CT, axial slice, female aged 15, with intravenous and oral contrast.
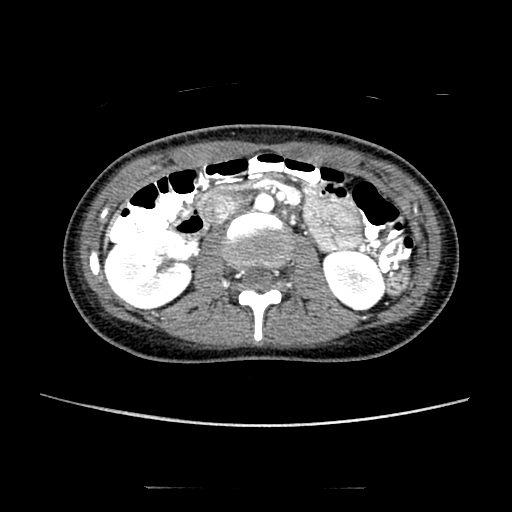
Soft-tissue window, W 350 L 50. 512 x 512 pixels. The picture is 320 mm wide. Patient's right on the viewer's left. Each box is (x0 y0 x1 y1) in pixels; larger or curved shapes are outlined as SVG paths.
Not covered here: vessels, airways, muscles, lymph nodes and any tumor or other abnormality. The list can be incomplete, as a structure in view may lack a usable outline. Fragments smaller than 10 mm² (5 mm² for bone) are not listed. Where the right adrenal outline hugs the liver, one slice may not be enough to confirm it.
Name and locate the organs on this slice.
| Label | Position |
|---|---|
| Liver | outline M122 203L123 204L111 225L104 245L108 224L112 216Z |
| Duodenum | outline M249 180H257V182L249 187L218 191L209 195L206 198L203 205L202 213L207 226V230L202 235L191 238L170 227L172 224L184 217L190 211L194 203V198L204 193L209 187Z |
| Small bowel | outline M327 183L338 184L347 190L359 215L363 239L373 256L349 248L331 249L323 252L316 246L301 211L306 198L303 185L306 184L314 188Z |
| Large bowel | outline M262 151L359 174L380 186L402 212L415 236L416 254L408 290L398 298L388 294L378 256L364 236L362 217L352 193L346 185L336 181L312 184L294 175L276 173L209 183L192 196L187 209L165 227L141 230L115 242L110 241L112 228L127 200L142 186L181 168Z |
| Right kidney | outline M156 229L178 234L184 244L175 254L154 257L150 261L152 268L161 273L173 264L181 263L189 268L191 276L187 285L171 300L157 307L141 308L129 303L114 291L106 277L105 262L113 247L122 240Z |
| Left kidney | outline M336 251L356 252L371 259L377 266L383 279L385 294L368 309L360 310L350 307L338 299L331 290L324 272V262L330 253Z |
| Bone | (90 255 99 272); outline M265 210L280 222V226L278 228L264 227L257 229L247 235H241L233 239L228 236V229L231 223L236 218L250 212H260Z; outline M246 290H250L257 294H263L271 290H276L280 294L279 301L276 303L269 304L263 312L261 319V336L258 339L254 336V312L249 306L242 304L239 300L240 294Z |
| Body surface (skin) | outline M226 124H286L332 130L382 146L418 170L447 207L459 248L455 285L438 315L414 338L386 355L337 363L273 359L205 364L160 363L132 355L102 338L77 310L64 278V237L78 202L108 166L133 148L164 136Z |